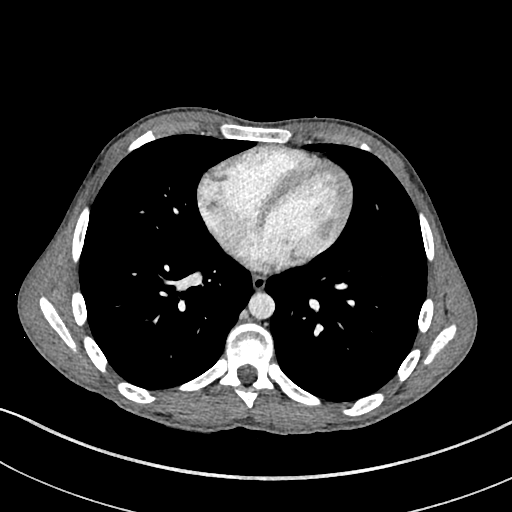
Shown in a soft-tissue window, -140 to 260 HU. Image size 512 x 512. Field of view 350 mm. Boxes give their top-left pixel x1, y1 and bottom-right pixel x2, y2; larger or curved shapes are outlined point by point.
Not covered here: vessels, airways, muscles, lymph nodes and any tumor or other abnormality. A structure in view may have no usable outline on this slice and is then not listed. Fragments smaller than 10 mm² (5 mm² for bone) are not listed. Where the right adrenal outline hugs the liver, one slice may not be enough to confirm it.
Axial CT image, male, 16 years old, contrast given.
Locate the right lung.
Outline [184, 134, 251, 143, 246, 149, 205, 169, 195, 187, 197, 211, 207, 231, 223, 252, 249, 273, 251, 294, 228, 331, 221, 353, 210, 367, 177, 385, 147, 389, 125, 379, 110, 364, 96, 342, 80, 286, 80, 257, 92, 205, 114, 169, 131, 152, 145, 144] with a hole [197, 269, 204, 276, 203, 286, 193, 286, 178, 293, 173, 286, 166, 286, 161, 281, 161, 275, 166, 279, 179, 279] with a hole [161, 289, 168, 293, 166, 298, 158, 293] with a hole [178, 295, 186, 301, 184, 312, 177, 309] with a hole [158, 314, 160, 318, 155, 326, 149, 320].
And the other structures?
Vertebral canal: outline [243, 365, 249, 365, 255, 368, 256, 377, 253, 382, 243, 383, 238, 379, 237, 371]
Left lung: outline [316, 144, 337, 144, 363, 150, 389, 169, 417, 214, 427, 266, 425, 297, 419, 308, 417, 331, 409, 351, 384, 384, 371, 393, 347, 401, 325, 399, 296, 384, 280, 367, 270, 329, 276, 303, 266, 290, 267, 280, 286, 270, 306, 266, 327, 250, 342, 233, 354, 204, 354, 187, 349, 174, 324, 151, 309, 147] with a hole [339, 281, 344, 281, 348, 287, 336, 290, 333, 285] with a hole [311, 297, 320, 303, 318, 312, 307, 303] with a hole [348, 298, 355, 301, 353, 307, 346, 303] with a hole [318, 322, 324, 329, 314, 336, 313, 328]
Heart: outline [258, 144, 285, 144, 323, 156, 343, 169, 352, 186, 351, 209, 333, 243, 304, 264, 270, 274, 253, 271, 229, 255, 208, 229, 197, 204, 198, 184, 209, 168]
Esophagus: x1=252 y1=274 x2=267 y2=290
Bone: outline [41, 298, 46, 299, 54, 308, 75, 344, 75, 350, 64, 341, 45, 317, 40, 307]; outline [85, 209, 87, 209, 88, 212, 87, 226, 85, 229, 85, 234, 83, 237, 83, 243, 81, 246, 79, 256, 76, 260, 74, 260, 72, 255, 73, 234, 77, 221]; outline [75, 293, 79, 293, 82, 296, 86, 311, 85, 319, 83, 323, 80, 325, 76, 322, 72, 310, 72, 296]; outline [86, 337, 89, 337, 94, 341, 105, 357, 106, 363, 104, 371, 96, 367, 88, 355, 84, 346, 84, 339]; outline [121, 383, 127, 383, 142, 388, 154, 399, 147, 403, 136, 402, 131, 399, 128, 399, 118, 389, 118, 385]; x1=129 y1=131 x2=154 y2=149; outline [241, 325, 258, 326, 269, 334, 272, 353, 268, 363, 275, 364, 295, 385, 314, 396, 319, 401, 317, 404, 308, 405, 296, 401, 268, 373, 267, 378, 273, 386, 258, 389, 254, 387, 258, 372, 249, 363, 240, 365, 236, 369, 239, 380, 239, 384, 236, 386, 220, 383, 228, 372, 226, 370, 196, 390, 180, 389, 182, 385, 209, 370, 219, 360, 228, 359, 228, 338, 232, 331]; outline [225, 124, 253, 128, 286, 130, 290, 135, 285, 141, 281, 142, 268, 142, 227, 137, 222, 130, 222, 127]; x1=236 y1=390 x2=256 y2=407; outline [374, 394, 380, 394, 383, 398, 379, 405, 373, 409, 359, 415, 349, 415, 344, 412, 344, 410, 350, 409, 358, 400]; outline [414, 350, 419, 351, 419, 357, 415, 367, 405, 379, 401, 380, 398, 374, 398, 370, 406, 357]; outline [429, 299, 431, 300, 433, 305, 432, 317, 428, 328, 425, 331, 422, 331, 419, 327, 418, 319, 423, 304]; outline [421, 214, 425, 218, 433, 238, 434, 253, 431, 259, 429, 259, 427, 256, 424, 247, 424, 240, 422, 236, 422, 229, 420, 223]; outline [453, 325, 455, 327, 453, 336, 434, 355, 429, 363, 424, 363, 424, 361, 431, 351, 430, 349, 434, 341, 439, 334, 446, 328]
Body surface (skin): outline [182, 106, 209, 108, 254, 122, 295, 118, 346, 120, 368, 128, 393, 145, 422, 183, 473, 301, 477, 320, 475, 336, 459, 364, 423, 396, 363, 429, 278, 435, 252, 429, 201, 433, 160, 425, 74, 383, 49, 363, 31, 342, 20, 320, 18, 295, 25, 277, 56, 232, 105, 146, 145, 116]